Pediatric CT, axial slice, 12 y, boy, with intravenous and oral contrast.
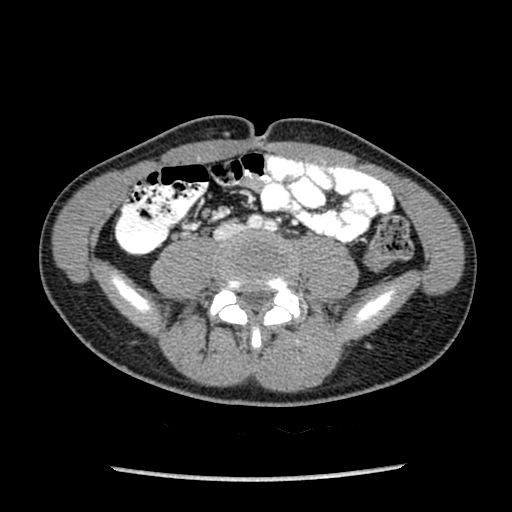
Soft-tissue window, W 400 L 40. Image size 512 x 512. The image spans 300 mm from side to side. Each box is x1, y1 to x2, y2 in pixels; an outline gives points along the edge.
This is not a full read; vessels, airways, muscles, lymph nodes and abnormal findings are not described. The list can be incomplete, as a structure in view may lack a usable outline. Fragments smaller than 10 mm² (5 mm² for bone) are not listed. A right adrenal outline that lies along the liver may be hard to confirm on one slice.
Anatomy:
The large bowel is at outline [182, 164, 206, 166, 210, 180, 204, 192, 154, 251, 141, 255, 124, 250, 114, 240, 113, 230, 132, 185, 155, 168]; outline [386, 214, 400, 215, 408, 220, 409, 226, 407, 234, 414, 245, 414, 252, 407, 261, 396, 260, 376, 273, 367, 269, 362, 264, 362, 258, 378, 223]. Small bowel: outline [253, 151, 353, 169, 373, 176, 391, 189, 395, 210, 375, 215, 368, 229, 347, 243, 324, 237, 285, 211, 263, 211, 260, 197, 251, 189, 236, 184, 221, 185, 212, 176, 210, 164]. Bone: outline [115, 277, 121, 280, 144, 299, 149, 307, 148, 309, 142, 311, 126, 299, 120, 293, 113, 282, 113, 279]; outline [224, 289, 229, 290, 234, 294, 236, 297, 235, 303, 245, 312, 247, 321, 244, 324, 226, 321, 222, 319, 217, 313, 212, 314, 210, 312, 210, 308, 215, 296]; x1=252 y1=328 x2=261 y2=347; outline [277, 278, 281, 279, 286, 284, 286, 288, 298, 298, 299, 315, 295, 317, 293, 314, 291, 314, 291, 318, 288, 321, 278, 324, 266, 325, 264, 324, 264, 316, 268, 311, 274, 307, 274, 298, 278, 292, 275, 288, 270, 286, 268, 281]; outline [390, 291, 392, 292, 389, 297, 390, 299, 382, 308, 366, 319, 360, 321, 357, 319, 357, 314, 369, 302, 375, 300, 381, 295]. Body surface (skin): outline [213, 115, 238, 116, 258, 127, 287, 118, 309, 118, 334, 124, 401, 160, 450, 198, 469, 226, 477, 265, 473, 296, 465, 320, 438, 359, 399, 383, 345, 399, 292, 407, 231, 405, 181, 395, 133, 377, 100, 358, 71, 331, 51, 305, 40, 278, 40, 235, 52, 204, 67, 185, 96, 164, 174, 126].